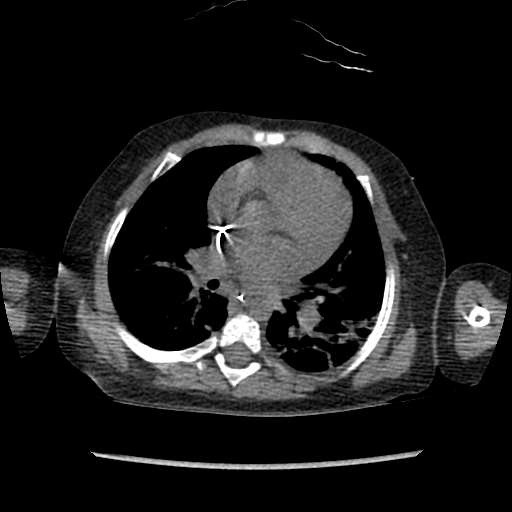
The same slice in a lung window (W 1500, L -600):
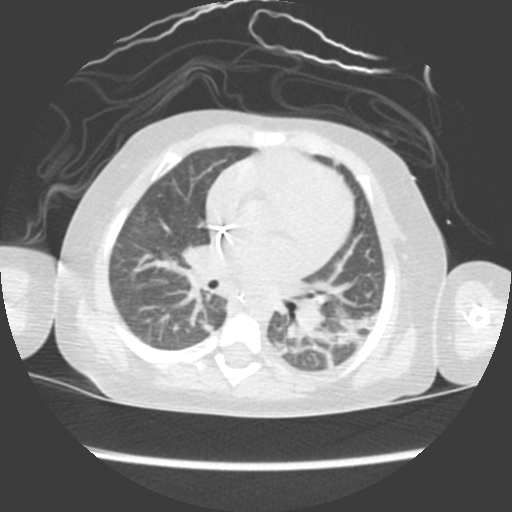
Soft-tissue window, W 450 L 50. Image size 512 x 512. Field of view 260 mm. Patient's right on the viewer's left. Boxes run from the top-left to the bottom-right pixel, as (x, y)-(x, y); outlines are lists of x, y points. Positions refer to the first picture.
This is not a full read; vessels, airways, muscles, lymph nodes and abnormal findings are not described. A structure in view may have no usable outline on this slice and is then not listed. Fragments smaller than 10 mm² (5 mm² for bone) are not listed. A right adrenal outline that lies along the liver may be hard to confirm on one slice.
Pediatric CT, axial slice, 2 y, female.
On this slice:
- Right lung: outline (215, 146) (247, 146) (249, 155) (224, 169) (207, 193) (205, 221) (209, 229) (209, 243) (190, 246) (184, 251) (187, 268) (169, 261) (157, 260) (154, 263) (187, 278) (191, 288) (185, 301) (196, 299) (194, 315) (202, 306) (201, 289) (224, 298) (225, 320) (218, 329) (205, 323) (203, 327) (208, 335) (193, 345) (182, 349) (159, 349) (137, 337) (121, 318) (108, 281) (110, 255) (126, 218) (147, 188) (191, 152)
- Heart: outline (272, 149) (299, 153) (336, 174) (351, 199) (351, 221) (333, 253) (307, 275) (276, 287) (243, 287) (223, 279) (214, 266) (207, 198) (211, 187) (226, 169)
- Vertebral canal: outline (234, 343) (241, 343) (245, 345) (249, 351) (249, 358) (247, 362) (243, 365) (234, 366) (226, 358) (224, 352) (225, 349)
- Esophagus: (232, 290)-(251, 305)
- Left lung: outline (316, 154) (345, 164) (361, 185) (381, 242) (385, 282) (381, 306) (367, 323) (368, 332) (359, 339) (356, 351) (339, 365) (306, 372) (283, 360) (267, 340) (265, 329) (272, 313) (284, 311) (283, 301) (302, 290) (303, 279) (329, 258) (350, 226) (351, 196) (333, 170) (310, 158) with a hole (310, 300) (318, 306) (320, 320) (310, 330) (303, 331) (297, 323) (296, 312) (303, 302)
- Bone: outline (124, 210) (125, 214) (123, 221) (115, 235) (113, 242) (107, 248) (106, 251) (105, 245) (110, 229) (116, 218); outline (119, 329) (123, 330) (140, 343) (159, 351) (185, 351) (188, 349) (192, 349) (197, 345) (200, 345) (214, 337) (216, 339) (216, 344) (208, 352) (202, 354) (192, 361) (179, 360) (174, 362) (153, 362) (148, 361) (137, 354) (122, 339) (119, 333); outline (169, 152) (177, 156) (179, 159) (171, 165) (163, 166) (154, 177) (155, 171); (198, 362)-(201, 368); outline (218, 354) (222, 355) (224, 365) (232, 369) (244, 369) (254, 362) (258, 364) (259, 367) (254, 372) (242, 378) (234, 385) (228, 379) (218, 364) (216, 360) (216, 356); outline (242, 315) (245, 315) (250, 318) (250, 321) (253, 320) (258, 326) (257, 328) (259, 331) (259, 349) (257, 351) (253, 351) (240, 338) (231, 343) (226, 343) (224, 345) (220, 344) (220, 341) (224, 334) (224, 328) (228, 322) (233, 318); (255, 133)-(283, 144); outline (391, 274) (393, 275) (394, 281) (393, 299) (391, 311) (389, 313) (389, 317) (384, 330) (374, 347) (363, 360) (352, 369) (349, 369) (360, 356) (362, 348) (376, 325) (378, 316) (383, 305) (387, 278); (358, 176)-(371, 196); outline (475, 306) (483, 307) (490, 313) (489, 321) (484, 326) (474, 327) (465, 318) (465, 316) (469, 316)
- Body surface (skin): outline (202, 111) (327, 122) (368, 136) (391, 151) (409, 172) (449, 261) (457, 265) (489, 264) (510, 274) (510, 300) (494, 347) (480, 375) (467, 383) (440, 379) (416, 393) (387, 403) (347, 411) (272, 417) (227, 415) (123, 403) (99, 389) (55, 343) (48, 341) (33, 349) (22, 348) (14, 337) (1, 301) (1, 247) (55, 254) (64, 243) (74, 215) (90, 187) (135, 135) (163, 120)